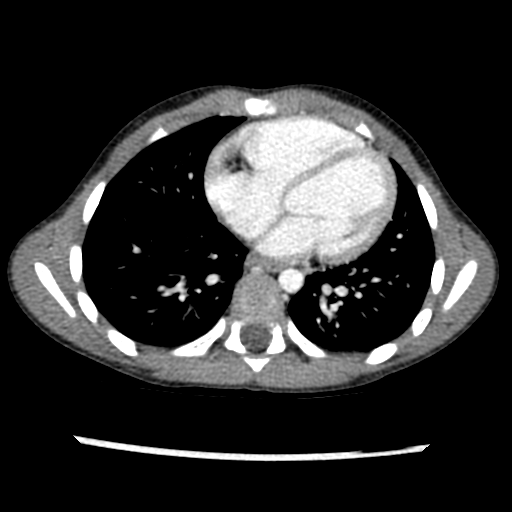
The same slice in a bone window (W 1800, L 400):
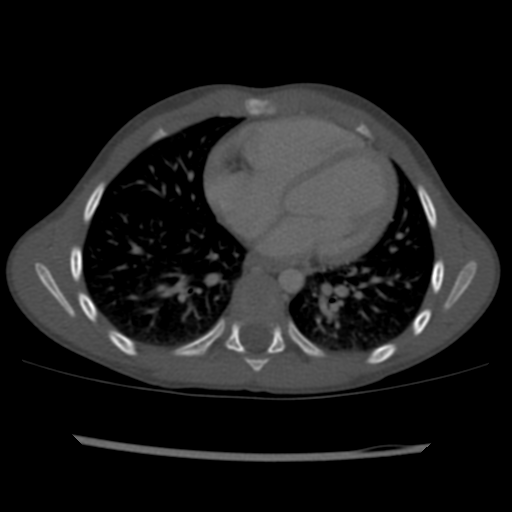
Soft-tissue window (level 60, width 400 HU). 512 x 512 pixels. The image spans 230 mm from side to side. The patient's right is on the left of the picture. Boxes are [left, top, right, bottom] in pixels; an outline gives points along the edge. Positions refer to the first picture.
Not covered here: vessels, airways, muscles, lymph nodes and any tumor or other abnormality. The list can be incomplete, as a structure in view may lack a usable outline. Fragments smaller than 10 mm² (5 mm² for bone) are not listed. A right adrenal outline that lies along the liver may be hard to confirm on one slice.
Axial CT, male, 6 years old, IV and oral contrast given.
Outlined structures:
| Label | Position |
|---|---|
| Right lung | outline 213,116 242,119 213,146 203,171 203,190 211,210 246,250 242,271 233,286 227,307 204,333 175,345 138,341 114,326 88,293 82,260 86,232 107,185 130,160 154,142 with a hole 210,273 217,273 220,280 209,286 204,279 with a hole 182,278 188,289 183,302 175,294 167,296 164,293; about 50.1 cm² on this slice |
| Heart | outline 278,115 307,115 337,123 365,138 388,160 395,176 393,210 378,236 361,251 345,259 325,263 266,255 239,239 213,210 206,192 205,171 218,142 243,124; about 45.1 cm² on this slice |
| Spinal canal | outline 255,323 259,323 266,326 270,333 270,339 267,345 261,349 255,350 246,347 241,339 243,329 246,326 |
| Esophagus | [250, 255, 278, 272] |
| Left lung | outline 397,168 404,172 415,188 433,242 433,265 421,306 399,335 371,349 332,350 319,345 298,329 288,313 288,304 309,275 348,264 376,242 394,212 398,193 with a hole 326,282 333,286 353,286 361,294 356,297 351,291 342,299 337,312 328,316 320,307 320,288; about 25.6 cm² on this slice |
| Skeleton | outline 37,262 43,264 49,270 59,289 75,312 75,315 73,317 70,316 39,279 35,270 35,264; [69, 246, 81, 281]; [77, 292, 97, 322]; [83, 182, 104, 222]; [108, 330, 136, 355]; [151, 128, 166, 140]; outline 221,319 225,321 225,327 223,332 211,343 203,354 191,356 180,356 174,354 173,352 176,349 193,342 205,335; [225, 321, 245, 353]; [244, 357, 269, 371]; [245, 98, 275, 115]; [267, 325, 285, 353]; outline 290,321 308,341 323,352 323,356 316,357 307,354 290,337 288,334 287,325; [356, 123, 371, 137]; [366, 343, 396, 364]; [412, 308, 431, 335]; [418, 184, 437, 227]; [431, 259, 444, 293]; outline 471,260 473,260 476,263 476,269 470,283 456,301 448,309 444,309 444,303 448,298 458,274 463,267 |
| Outer skin contour | outline 291,84 338,88 363,98 391,117 419,145 451,196 487,238 497,259 497,283 483,312 461,335 429,357 377,381 338,391 295,394 176,388 147,383 65,347 30,320 9,287 6,277 9,257 19,240 67,197 126,124 151,106 195,88 |